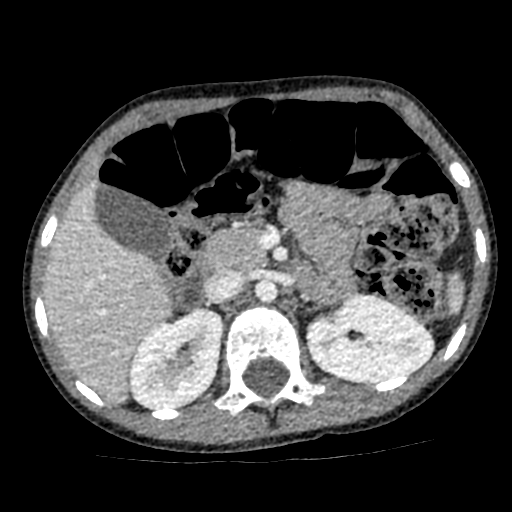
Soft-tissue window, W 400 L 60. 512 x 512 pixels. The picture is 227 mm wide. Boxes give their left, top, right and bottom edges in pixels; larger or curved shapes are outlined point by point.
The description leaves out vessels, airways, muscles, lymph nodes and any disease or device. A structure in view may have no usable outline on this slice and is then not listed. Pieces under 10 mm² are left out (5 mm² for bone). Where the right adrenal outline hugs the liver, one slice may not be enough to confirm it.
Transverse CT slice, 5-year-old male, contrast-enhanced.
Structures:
Vertebral canal at left=242, top=357, right=289, bottom=398. Liver: outline (90, 180) (93, 180) (91, 216) (95, 226) (114, 245) (156, 265) (163, 276) (169, 303) (167, 314) (142, 335) (130, 354) (127, 398) (119, 404) (110, 403) (73, 371) (56, 344) (45, 306) (46, 270) (62, 217) (72, 197). Gallbladder at outline (96, 184) (136, 196) (150, 203) (166, 216) (171, 224) (173, 235) (169, 247) (161, 257) (153, 258) (128, 251) (109, 239) (99, 229) (92, 210) (92, 197). Spleen: left=444, top=268, right=464, bottom=317. Pancreas at left=202, top=228, right=267, bottom=270. The duodenum is at outline (199, 256) (201, 257) (203, 264) (213, 272) (205, 279) (203, 283) (203, 306) (194, 310) (177, 311) (171, 306) (169, 294) (170, 288) (187, 272). Small bowel at outline (290, 179) (350, 192) (387, 194) (393, 198) (391, 206) (359, 229) (350, 265) (354, 291) (325, 307) (308, 303) (299, 294) (291, 275) (279, 267) (290, 255) (292, 239) (276, 216) (284, 198) (278, 184). Large bowel at outline (253, 97) (382, 100) (423, 139) (461, 200) (459, 235) (438, 260) (438, 265) (447, 273) (439, 321) (423, 323) (389, 299) (356, 287) (353, 260) (360, 235) (369, 224) (393, 207) (395, 198) (391, 193) (344, 189) (312, 181) (300, 171) (299, 175) (291, 178) (270, 173) (258, 166) (257, 148) (234, 164) (251, 168) (261, 176) (263, 190) (272, 196) (273, 206) (263, 215) (228, 221) (215, 229) (184, 272) (173, 283) (167, 284) (158, 262) (174, 242) (172, 220) (151, 201) (101, 183) (97, 179) (100, 163) (110, 147) (130, 132) (187, 114) (220, 110). The right kidney is at outline (199, 311) (216, 313) (222, 323) (219, 361) (210, 385) (196, 398) (175, 407) (153, 409) (142, 405) (132, 397) (129, 388) (130, 365) (136, 347) (153, 328). Left kidney: outline (362, 294) (390, 302) (430, 334) (434, 342) (431, 355) (415, 371) (385, 381) (362, 383) (333, 375) (312, 359) (306, 344) (310, 324) (344, 299). Bone at left=35, top=298, right=48, bottom=335; left=41, top=216, right=57, bottom=246; left=76, top=381, right=103, bottom=405; left=152, top=408, right=178, bottom=420; outline (257, 307) (275, 310) (293, 328) (299, 350) (299, 367) (304, 378) (310, 384) (324, 387) (322, 393) (313, 396) (310, 404) (286, 397) (279, 397) (272, 402) (287, 383) (290, 371) (272, 355) (257, 355) (247, 363) (241, 378) (245, 386) (261, 399) (250, 402) (235, 414) (215, 405) (230, 387) (226, 349) (231, 326) (243, 312); left=376, top=376, right=406, bottom=391; left=444, top=324, right=465, bottom=359; left=450, top=162, right=469, bottom=187; left=475, top=229, right=486, bottom=261. The body surface (skin) is at outline (317, 75) (368, 78) (403, 89) (439, 121) (474, 166) (491, 209) (497, 269) (489, 311) (470, 353) (456, 372) (425, 401) (388, 423) (364, 431) (258, 451) (187, 454) (138, 445) (98, 427) (75, 410) (55, 387) (36, 354) (24, 316) (22, 280) (26, 247) (48, 192) (90, 135) (119, 108) (144, 94) (188, 84) (257, 82).